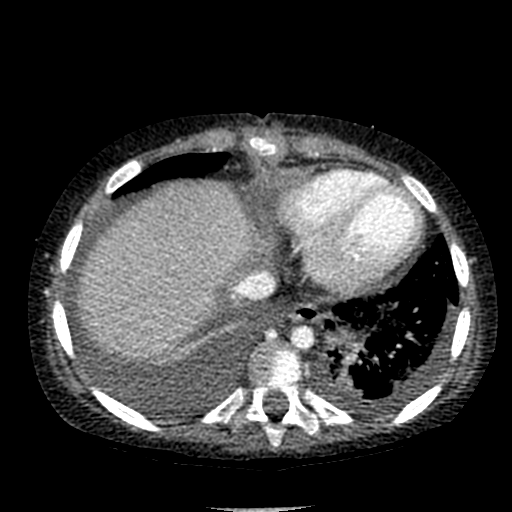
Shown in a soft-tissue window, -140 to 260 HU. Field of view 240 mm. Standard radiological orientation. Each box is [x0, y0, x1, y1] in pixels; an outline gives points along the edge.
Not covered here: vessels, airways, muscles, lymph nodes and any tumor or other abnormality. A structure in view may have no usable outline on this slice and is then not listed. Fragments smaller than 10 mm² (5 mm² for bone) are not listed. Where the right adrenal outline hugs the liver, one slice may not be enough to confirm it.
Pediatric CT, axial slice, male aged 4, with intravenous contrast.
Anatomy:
Spinal canal: [262, 393, 288, 415]
Right lung: outline 216,152 225,152 227,154 227,159 219,168 213,171 197,176 180,176 163,179 135,191 121,194 116,193 120,187 156,162 181,154
Left lung: outline 436,233 442,234 447,242 459,286 459,301 449,312 427,360 388,396 367,399 354,386 349,373 362,349 362,342 354,332 338,322 332,308 343,300 387,288 404,273 426,239
Heart: outline 321,164 361,166 394,180 418,202 427,228 419,252 397,277 373,290 340,300 315,297 299,289 285,273 269,229 270,204 278,188 296,172
Esophagus: [289, 303, 319, 323]
Liver: outline 189,182 214,184 233,194 253,230 255,250 250,259 219,286 212,313 165,355 152,359 128,359 106,353 91,342 78,317 76,294 84,261 101,233 132,205 156,190
Skeleton: outline 57,302 61,305 65,314 71,343 71,353 68,353 61,344 54,327 53,312; outline 78,224 81,226 79,240 68,266 63,270 60,266 62,247 70,231; outline 96,391 105,394 117,402 137,412 157,429 143,429 136,425 128,423 111,412 94,394; outline 133,161 135,161 139,165 138,172 112,191 107,191 106,188 111,177 126,164; outline 238,389 240,389 242,393 242,399 239,403 240,406 234,413 230,415 227,421 205,421 205,417 211,411; [246, 388, 266, 421]; [250, 137, 274, 154]; [266, 428, 282, 446]; outline 282,352 291,352 295,356 299,374 290,384 295,386 297,397 302,406 305,409 312,411 315,415 317,420 317,429 314,433 309,433 304,427 296,423 285,423 283,421 284,416 289,409 290,403 288,397 280,388 269,385 278,365 277,361 281,357 280,353; outline 307,391 311,392 339,410 343,411 349,417 350,420 345,423 327,423 305,397; outline 436,386 439,388 437,394 421,411 405,421 398,423 395,422 396,418 409,403; outline 404,177 412,178 424,187 435,205 433,210 428,209 412,193 405,184 403,179; [451, 245, 468, 285]; [452, 310, 469, 356]
Outer skin contour: outline 229,112 314,114 369,126 421,151 455,185 471,210 487,246 495,280 497,330 479,379 461,407 446,422 394,443 338,455 222,461 143,449 96,437 70,425 53,408 34,369 27,317 32,258 52,208 76,173 118,138 171,118